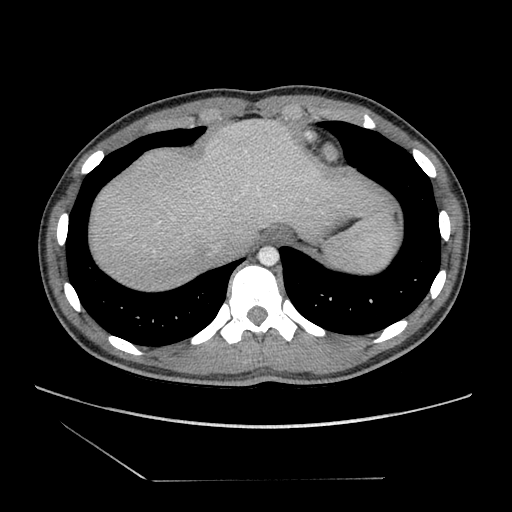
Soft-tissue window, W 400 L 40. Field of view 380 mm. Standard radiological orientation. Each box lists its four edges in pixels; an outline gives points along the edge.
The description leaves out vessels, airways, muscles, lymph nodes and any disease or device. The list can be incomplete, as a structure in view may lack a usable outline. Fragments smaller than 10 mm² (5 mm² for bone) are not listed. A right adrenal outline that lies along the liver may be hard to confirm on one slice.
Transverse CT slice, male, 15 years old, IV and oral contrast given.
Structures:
[{"structure": "right lung", "location": ["outline (200, 127) (203, 132) (190, 143) (146, 149) (100, 187) (89, 207) (85, 229) (89, 255) (100, 271) (129, 290) (144, 294) (169, 292) (211, 270) (235, 263) (227, 280) (225, 297) (215, 316) (204, 327) (171, 343) (134, 343) (104, 328) (87, 311) (70, 281) (66, 255) (70, 214) (84, 179) (109, 154) (149, 134)"]},
{"structure": "liver", "location": ["outline (257, 118) (276, 120) (284, 125) (323, 176) (357, 178) (379, 190) (390, 201) (311, 234) (299, 233) (287, 223) (276, 223) (245, 253) (171, 289) (135, 289) (118, 282) (99, 266) (90, 245) (90, 222) (96, 198) (105, 186) (147, 152) (161, 148) (198, 152) (222, 128)"]},
{"structure": "spinal canal", "location": ["outline (254, 306) (260, 306) (266, 312) (265, 318) (258, 323) (253, 322) (247, 316) (247, 313) (250, 308)"]},
{"structure": "esophagus", "location": ["outline (273, 230) (280, 230) (284, 233) (285, 239) (283, 242) (276, 244) (269, 240) (269, 234)"]},
{"structure": "left lung", "location": ["outline (325, 122) (346, 122) (372, 130) (402, 148) (429, 179) (437, 209) (439, 267) (427, 292) (406, 315) (367, 333) (340, 333) (309, 320) (296, 308) (284, 285) (280, 257) (283, 247) (304, 254) (330, 272) (372, 278) (388, 269) (404, 244) (406, 221) (400, 201) (389, 189) (348, 162) (340, 140) (322, 124)"]},
{"structure": "heart", "location": ["outline (308, 131) (316, 132) (333, 144) (338, 152) (338, 160) (335, 163) (326, 162) (306, 142) (304, 134)"]},
{"structure": "spleen", "location": ["outline (389, 209) (395, 213) (398, 244) (386, 266) (375, 273) (362, 275) (342, 271) (325, 258) (321, 247) (325, 241) (344, 232) (361, 220)"]},
{"structure": "skeleton", "location": ["outline (63, 214) (67, 216) (67, 233) (65, 240) (62, 244) (60, 244) (57, 239) (57, 225) (60, 217)", "outline (67, 283) (73, 288) (77, 296) (79, 301) (79, 310) (76, 310) (66, 297) (64, 285)", "outline (98, 151) (100, 151) (103, 154) (103, 157) (99, 163) (89, 171) (83, 172) (82, 166) (86, 160) (92, 154)", "outline (111, 336) (129, 342) (140, 353) (132, 354) (118, 349) (110, 342) (109, 338)", "outline (247, 266) (258, 266) (269, 271) (276, 281) (281, 307) (287, 300) (302, 317) (321, 328) (323, 334) (313, 335) (293, 320) (296, 328) (289, 340) (275, 328) (269, 327) (265, 331) (258, 332) (246, 329) (238, 341) (229, 343) (221, 334) (220, 327) (209, 339) (193, 343) (193, 337) (214, 320) (222, 306) (224, 304) (230, 306) (234, 277) with a hole (254, 305) (263, 307) (268, 313) (259, 326) (254, 325) (246, 317) (248, 310)", "left=364, top=115, right=374, bottom=127", "outline (399, 321) (406, 322) (406, 325) (398, 334) (381, 342) (375, 341) (387, 327)", "outline (414, 150) (421, 152) (432, 163) (435, 169) (434, 176) (428, 175) (419, 165) (414, 158)", "outline (441, 271) (445, 272) (445, 281) (439, 293) (433, 298) (430, 289) (436, 276)", "outline (442, 211) (444, 211) (447, 214) (450, 222) (450, 232) (446, 240) (442, 236) (439, 226) (439, 215)"]},
{"structure": "outer skin contour", "location": ["outline (292, 85) (343, 90) (381, 104) (423, 135) (451, 168) (467, 203) (469, 245) (461, 285) (445, 317) (424, 340) (396, 359) (350, 379) (318, 385) (275, 382) (239, 388) (182, 385) (138, 377) (93, 357) (70, 336) (57, 318) (44, 289) (38, 259) (42, 215) (69, 164) (106, 127) (146, 104) (214, 88) (266, 90)"]}]